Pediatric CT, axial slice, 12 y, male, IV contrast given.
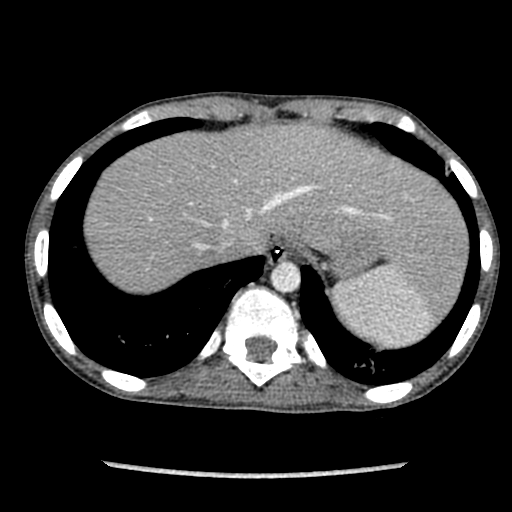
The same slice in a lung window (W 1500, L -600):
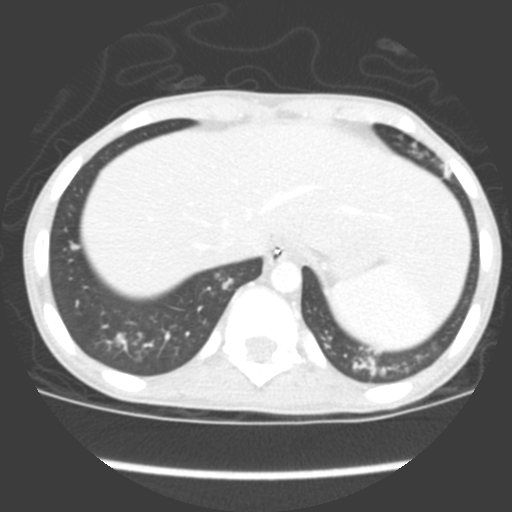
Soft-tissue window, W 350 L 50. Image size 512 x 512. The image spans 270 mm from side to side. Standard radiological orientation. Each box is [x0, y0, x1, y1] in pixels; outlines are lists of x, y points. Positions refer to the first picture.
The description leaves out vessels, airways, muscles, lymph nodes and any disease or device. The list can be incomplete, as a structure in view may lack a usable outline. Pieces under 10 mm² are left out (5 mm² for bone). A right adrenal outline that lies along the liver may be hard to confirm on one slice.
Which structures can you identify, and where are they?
Right lung: outline 170,118 188,118 198,124 130,147 112,159 95,179 81,215 81,243 93,269 116,292 130,298 151,298 209,268 257,256 262,258 263,264 256,279 235,291 203,346 186,363 158,375 133,375 93,359 70,336 56,308 50,286 50,229 60,197 83,164 115,138 135,128
Liver: outline 280,121 312,121 337,128 429,174 448,192 463,218 468,251 459,290 440,321 410,268 400,259 385,260 380,242 366,233 350,236 330,251 316,249 288,237 270,235 255,255 200,267 162,289 143,295 118,288 100,272 88,248 85,217 94,187 110,165 143,144 173,134 216,132 242,124
Vertebral canal: [248, 337, 272, 358]
Esophagus: [267, 240, 289, 264]
Left lung: outline 377,122 397,128 424,144 442,162 443,176 453,175 457,179 475,216 479,275 459,330 450,345 428,367 390,383 363,383 334,367 306,326 300,311 302,268 308,266 317,275 337,323 365,344 369,353 376,355 411,348 436,331 460,297 470,261 470,231 452,192 439,177 389,149 371,129 with a hole 369,355 376,362 374,375 365,368 353,367 355,361 360,363
Stomach: [329, 235, 380, 277]
Spleen: outline 391,261 399,262 408,269 436,322 415,343 387,348 352,333 338,317 331,292 338,282
Bone: [34, 231, 48, 275]; outline 46,305 49,305 53,308 63,324 73,345 73,353 67,351 58,342 51,332 44,316 44,307; outline 77,157 81,159 79,167 60,194 53,199 51,197 51,192 55,181 63,169; [103, 371, 144, 391]; [123, 112, 150, 128]; [201, 332, 219, 356]; outline 250,290 264,290 287,306 295,325 297,339 294,348 300,359 260,385 253,382 234,364 229,359 230,355 223,349 227,328 233,318 231,315 234,306 with a hole 257,333 269,335 277,342 277,349 271,358 272,364 259,364 245,359 244,341; [305, 335, 324, 366]; [366, 383, 411, 402]; [398, 116, 413, 131]; outline 451,160 455,160 466,170 475,186 475,196 471,195 464,188 451,168; outline 475,305 479,307 479,318 477,324 464,345 456,353 450,355 452,346 470,310; [480, 230, 492, 270]
Body surface (skin): outline 212,91 345,95 388,102 415,116 464,163 493,220 499,246 499,266 483,329 467,358 444,382 412,402 389,409 285,415 121,399 78,377 54,354 34,316 24,260 28,223 44,188 73,153 132,110 164,98